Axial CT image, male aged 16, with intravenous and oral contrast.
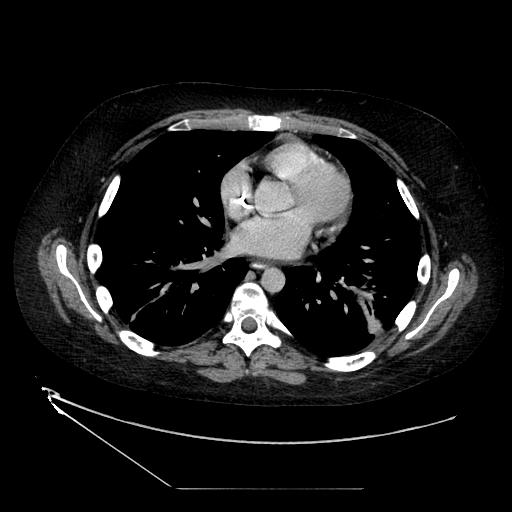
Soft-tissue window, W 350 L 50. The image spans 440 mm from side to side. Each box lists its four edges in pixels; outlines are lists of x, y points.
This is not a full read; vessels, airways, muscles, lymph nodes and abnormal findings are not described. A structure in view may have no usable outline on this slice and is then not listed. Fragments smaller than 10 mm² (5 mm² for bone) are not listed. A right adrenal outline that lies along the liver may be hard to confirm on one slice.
On this slice:
- Right lung: outline (191, 130) (270, 132) (272, 137) (242, 157) (221, 177) (221, 246) (209, 252) (204, 246) (199, 259) (187, 261) (183, 258) (164, 267) (171, 273) (187, 272) (189, 275) (186, 276) (190, 278) (217, 266) (224, 272) (227, 260) (242, 258) (247, 265) (245, 274) (233, 289) (222, 315) (212, 326) (185, 343) (163, 345) (143, 337) (130, 324) (143, 308) (167, 294) (174, 281) (161, 279) (147, 287) (146, 291) (158, 289) (157, 294) (131, 313) (126, 322) (114, 305) (102, 270) (102, 222) (118, 193) (124, 171) (134, 157) (164, 134) with a hole (194, 196) (200, 202) (198, 208) (191, 202) with a hole (197, 213) (210, 221) (211, 229) (197, 219) with a hole (150, 258) (156, 262) (145, 264) (142, 261) with a hole (192, 281) (200, 285) (193, 294) (189, 292)
- Heart: outline (282, 134) (296, 136) (330, 152) (347, 172) (353, 193) (349, 218) (336, 238) (318, 254) (298, 263) (242, 257) (230, 248) (225, 237) (221, 196) (223, 177) (236, 164)
- Spinal canal: left=242, top=317, right=256, bottom=329
- Esophagus: left=251, top=262, right=266, bottom=268
- Left lung: outline (317, 136) (356, 140) (374, 152) (392, 174) (419, 234) (415, 284) (389, 326) (384, 325) (374, 305) (378, 291) (373, 281) (376, 262) (373, 258) (361, 258) (367, 265) (367, 270) (360, 274) (364, 279) (361, 284) (348, 284) (343, 275) (332, 282) (327, 291) (329, 296) (337, 302) (338, 295) (334, 289) (343, 288) (359, 307) (365, 329) (372, 337) (364, 347) (341, 355) (321, 355) (301, 343) (283, 323) (274, 304) (286, 285) (289, 268) (308, 266) (315, 271) (315, 282) (318, 284) (322, 280) (316, 258) (335, 243) (352, 218) (354, 189) (350, 174) (338, 157) (314, 140) with a hole (361, 243) (372, 248) (362, 250) (359, 247) with a hole (316, 297) (322, 301) (319, 305) (315, 302) with a hole (307, 301) (310, 303) (308, 311) (303, 306) with a hole (344, 302) (349, 308) (347, 315) (341, 307)
- Skeleton: outline (59, 245) (64, 246) (66, 249) (67, 270) (79, 285) (90, 307) (101, 318) (100, 320) (96, 319) (91, 314) (81, 300) (75, 284) (59, 270) (55, 258) (56, 248); left=87, top=245, right=101, bottom=272; left=96, top=286, right=112, bottom=312; outline (116, 176) (119, 178) (117, 190) (107, 210) (103, 214) (99, 215) (100, 205) (106, 191); outline (122, 331) (130, 331) (147, 340) (152, 344) (151, 349) (157, 353) (155, 355) (144, 355) (131, 349) (122, 341) (119, 334); left=169, top=118, right=190, bottom=129; outline (246, 282) (254, 283) (260, 287) (267, 300) (267, 309) (274, 314) (288, 331) (286, 332) (265, 322) (264, 324) (268, 331) (276, 336) (280, 343) (276, 347) (263, 343) (260, 344) (249, 355) (235, 343) (223, 342) (224, 337) (234, 324) (232, 318) (229, 321) (225, 319) (226, 315) (231, 312) (234, 293) with a hole (248, 315) (253, 317) (258, 325) (258, 328) (251, 334) (246, 334) (241, 330) (241, 321); left=247, top=115, right=281, bottom=130; left=326, top=351, right=374, bottom=371; outline (412, 301) (415, 303) (413, 315) (407, 325) (402, 330) (400, 330) (396, 323) (396, 318) (405, 306); outline (398, 180) (401, 181) (407, 188) (413, 199) (418, 211) (417, 217) (411, 212) (404, 201) (398, 188); outline (454, 268) (459, 272) (459, 278) (451, 295) (441, 301) (434, 308) (426, 323) (417, 333) (410, 338) (406, 338) (406, 334) (414, 330) (423, 321) (431, 307) (443, 295) (447, 287) (448, 275); left=417, top=255, right=430, bottom=283
- Outer skin contour: outline (170, 82) (348, 90) (407, 104) (446, 124) (477, 170) (497, 218) (503, 242) (501, 304) (493, 324) (474, 351) (451, 370) (376, 401) (319, 407) (258, 407) (180, 399) (123, 387) (65, 361) (41, 343) (22, 316) (12, 273) (14, 240) (26, 204) (62, 144) (91, 110) (124, 92)